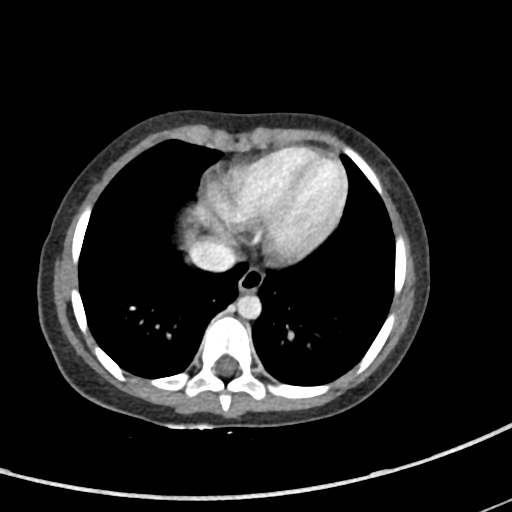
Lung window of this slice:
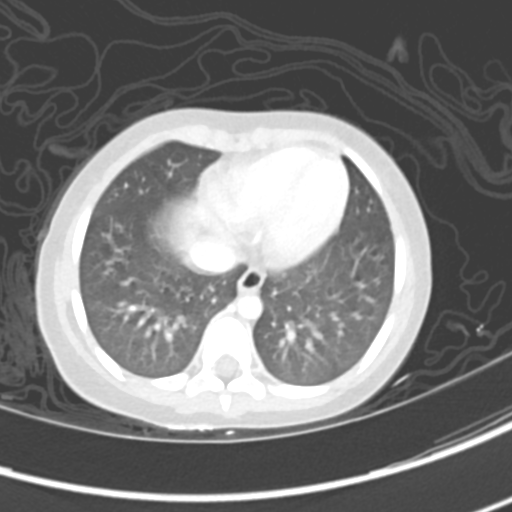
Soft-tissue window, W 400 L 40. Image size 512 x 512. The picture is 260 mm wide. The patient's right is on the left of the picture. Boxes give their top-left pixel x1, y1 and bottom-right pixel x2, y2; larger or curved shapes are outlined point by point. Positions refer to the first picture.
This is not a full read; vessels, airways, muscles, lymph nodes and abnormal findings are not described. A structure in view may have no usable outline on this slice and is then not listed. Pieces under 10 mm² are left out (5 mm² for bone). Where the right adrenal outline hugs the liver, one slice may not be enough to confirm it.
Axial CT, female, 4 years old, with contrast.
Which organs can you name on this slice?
Spinal canal, right lung, left lung, heart, esophagus and liver.
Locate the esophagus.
Outline [253, 268, 259, 270, 262, 273, 261, 282, 253, 293, 242, 294, 239, 290, 239, 281, 249, 270].
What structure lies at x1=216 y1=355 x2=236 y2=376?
Spinal canal.
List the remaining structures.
- Right lung: outline [169, 140, 220, 153, 219, 158, 201, 172, 191, 195, 172, 208, 163, 234, 169, 246, 183, 264, 199, 274, 223, 274, 239, 264, 246, 268, 237, 280, 237, 294, 209, 320, 187, 365, 172, 375, 144, 377, 118, 364, 96, 340, 88, 324, 78, 268, 90, 217, 102, 193, 133, 160] with a hole [179, 315, 184, 322, 174, 331, 169, 342, 163, 331]
- Left lung: outline [342, 156, 350, 159, 368, 180, 389, 217, 395, 247, 393, 295, 378, 332, 350, 369, 319, 385, 294, 385, 268, 372, 254, 346, 252, 327, 262, 312, 259, 289, 269, 271, 280, 271, 299, 263, 338, 227, 349, 188]
- Heart: outline [295, 143, 323, 148, 339, 159, 347, 179, 345, 200, 338, 223, 317, 246, 296, 261, 268, 267, 259, 247, 220, 240, 200, 223, 194, 210, 204, 177, 216, 164]
- Liver: outline [193, 205, 194, 207, 192, 212, 196, 220, 215, 240, 211, 241, 206, 239, 198, 239, 188, 249, 183, 249, 179, 242, 180, 216, 186, 208]
- Skeleton: outline [87, 210, 89, 210, 89, 216, 83, 234, 83, 239, 79, 253, 75, 261, 72, 254, 73, 236, 80, 217]; x1=72 y1=290 x2=85 y2=330; x1=95 y1=348 x2=123 y2=380; outline [179, 374, 184, 374, 187, 377, 184, 384, 178, 389, 168, 390, 158, 387, 152, 383, 152, 381, 154, 380, 175, 376]; outline [225, 317, 237, 320, 247, 333, 250, 348, 249, 372, 264, 389, 264, 395, 260, 399, 256, 399, 246, 391, 228, 389, 228, 384, 244, 372, 240, 363, 227, 352, 221, 354, 210, 368, 212, 374, 222, 382, 222, 389, 216, 391, 206, 389, 191, 396, 186, 392, 188, 383, 203, 368, 202, 355, 208, 329, 216, 321]; x1=220 y1=395 x2=230 y2=410; outline [281, 385, 301, 387, 326, 386, 327, 389, 324, 392, 311, 397, 289, 398, 282, 395, 277, 395, 272, 392, 269, 388, 269, 386, 276, 388]; outline [347, 149, 356, 154, 372, 171, 377, 179, 380, 191, 376, 188, 359, 166, 346, 152]; outline [390, 316, 393, 317, 393, 323, 383, 345, 371, 362, 363, 370, 359, 372, 364, 357, 385, 322]; outline [400, 239, 403, 242, 404, 246, 406, 265, 402, 286, 399, 290, 396, 290, 396, 247, 397, 242]
- Outer skin contour: outline [189, 109, 235, 113, 302, 112, 339, 120, 374, 142, 407, 183, 427, 236, 430, 267, 427, 303, 417, 332, 396, 369, 377, 390, 352, 408, 325, 419, 284, 427, 169, 429, 91, 402, 74, 390, 58, 369, 40, 327, 36, 287, 42, 247, 62, 199, 87, 164, 124, 131, 150, 117]